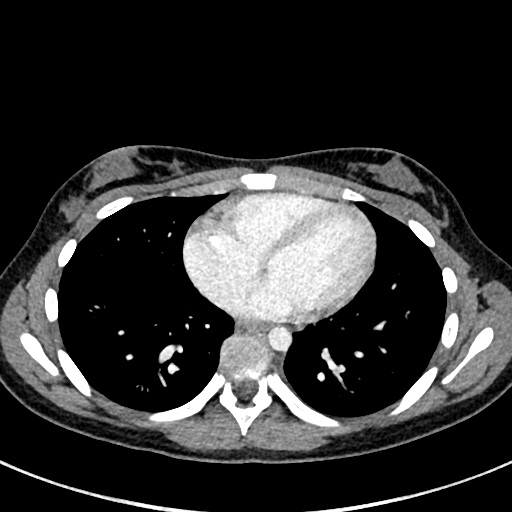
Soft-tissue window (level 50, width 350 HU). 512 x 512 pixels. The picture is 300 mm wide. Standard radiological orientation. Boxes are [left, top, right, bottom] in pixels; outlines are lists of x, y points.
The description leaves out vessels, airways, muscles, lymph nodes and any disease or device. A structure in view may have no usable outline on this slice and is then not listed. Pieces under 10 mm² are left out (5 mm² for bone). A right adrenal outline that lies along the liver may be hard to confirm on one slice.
Axial CT image, girl aged 12, with contrast.
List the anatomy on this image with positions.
Spinal canal: [233, 381, 257, 400]. The right lung is at outline 202,196 216,196 218,199 199,214 185,232 181,247 183,267 199,294 231,319 233,331 219,345 215,371 191,399 176,407 157,411 123,405 97,390 66,349 58,321 58,293 64,268 79,243 100,222 123,208 154,198 with a hole 170,343 180,343 184,349 171,359 179,368 173,374 167,372 166,363 157,361 159,352. Left lung at outline 362,203 406,226 427,247 441,272 445,311 437,343 427,364 400,397 369,413 338,415 320,411 305,401 289,381 284,362 297,332 323,321 330,322 357,297 374,273 377,235 372,222 360,208 with a hole 382,320 386,322 383,329 374,330 373,326 with a hole 325,346 333,359 346,367 341,382 319,356 with a hole 356,349 364,353 362,358 353,355 with a hole 319,371 326,375 323,382 315,376. Heart at outline 260,190 297,192 348,202 359,208 371,224 376,239 371,272 349,300 325,317 306,323 274,323 236,317 202,294 189,278 184,266 183,245 193,222 234,194. Esophagus at outline 241,320 267,325 270,327 267,333 266,341 239,331 238,322. Right breast at outline 127,146 145,146 155,154 178,158 188,167 189,173 166,181 125,184 106,190 95,196 77,219 68,225 58,211 59,202 80,182 95,160. The left breast is at outline 395,155 402,160 419,180 432,186 441,196 449,213 449,224 446,227 442,226 432,209 422,199 399,189 382,185 356,175 346,167 347,162 350,161 368,162 378,165. The bones are at outline 25,333 29,334 37,340 46,357 57,369 56,375 52,375 26,350 20,340 20,337; [45, 289, 57, 321]; [58, 240, 76, 266]; outline 59,350 63,351 70,358 81,373 89,388 89,395 82,393 66,375 60,364 58,357; outline 124,197 131,198 130,202 105,217 99,218 97,216 97,213 104,206 117,199; outline 215,374 223,376 224,382 198,411 191,415 174,420 156,421 151,419 151,416 154,414 178,408 191,401 205,388; outline 275,374 304,405 333,420 337,425 322,426 302,419 297,416 268,385 266,392 271,401 252,420 245,434 243,434 233,414 220,401 224,386 227,383 230,385 231,392 236,399 234,405 237,408 252,408 255,405 253,399 259,390 259,381 262,378; [241, 174, 276, 189]; [245, 364, 264, 378]; [343, 189, 363, 200]; outline 434,367 436,368 435,376 428,388 421,396 409,407 397,413 392,413 399,406 410,388 427,371; outline 411,220 422,225 430,233 434,240 434,244 432,246 427,245 411,229 409,225 409,222; [442, 268, 457, 292]; [442, 313, 458, 347]; outline 487,327 491,328 493,332 493,336 490,343 485,348 471,357 447,383 443,383 443,379 449,375 463,361 477,335. Skin surface: outline 139,144 178,146 239,158 272,158 328,148 364,146 393,150 414,159 448,188 479,238 510,262 510,389 475,415 433,435 374,453 307,463 205,463 175,459 97,441 35,414 0,383 1,269 20,249 45,206 65,181 98,156 116,148.